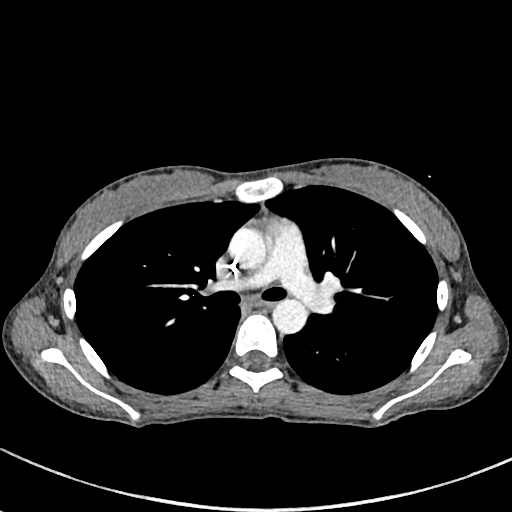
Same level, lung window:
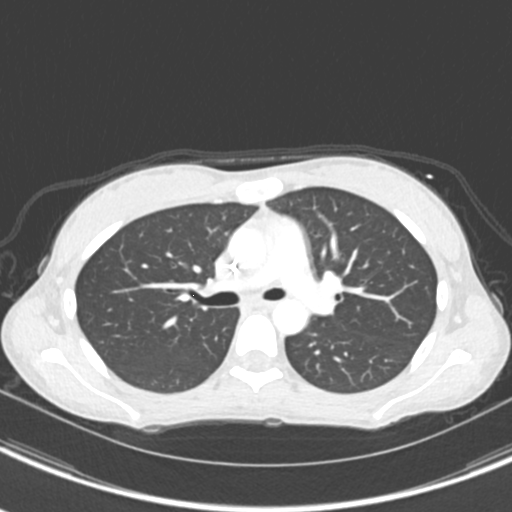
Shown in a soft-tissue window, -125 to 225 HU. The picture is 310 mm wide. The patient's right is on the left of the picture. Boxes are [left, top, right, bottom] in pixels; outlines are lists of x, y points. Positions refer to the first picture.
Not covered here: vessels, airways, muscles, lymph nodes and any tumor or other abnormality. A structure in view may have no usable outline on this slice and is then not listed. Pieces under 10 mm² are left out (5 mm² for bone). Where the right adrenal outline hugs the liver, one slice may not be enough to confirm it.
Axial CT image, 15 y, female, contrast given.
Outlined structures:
Right breast: outline 182,171 204,173 215,180 208,187 154,197 127,208 100,227 67,261 58,261 58,249 64,233 77,212 91,199 112,186 133,178
Right lung: outline 199,202 238,202 254,204 258,208 229,236 227,246 213,263 214,276 209,277 204,285 170,281 145,283 143,287 182,288 204,297 218,292 234,292 238,296 235,305 239,309 235,332 221,364 202,383 176,393 141,389 123,381 109,369 82,332 76,318 74,285 84,263 129,222 157,210 with a hole 184,291 191,298 182,302 177,297 with a hole 174,316 176,322 165,328 163,325
Spinal canal: [243, 352, 267, 370]
Esophagus: [249, 294, 275, 308]
Left lung: outline 307,186 346,190 382,206 425,249 437,273 437,312 431,328 399,374 366,391 333,393 316,387 294,370 284,351 284,339 300,331 313,314 325,316 334,311 337,294 351,292 387,302 392,297 364,293 362,287 346,287 328,269 320,279 314,276 304,232 293,219 278,211 280,195 with a hole 332,235 336,237 335,258 329,244 with a hole 354,250 356,256 346,274 344,272
Left breast: outline 338,163 356,163 380,168 405,178 424,190 437,202 453,223 461,245 458,258 455,261 447,260 422,219 411,208 385,190 310,170 313,166
Bones: outline 50,348 58,349 62,353 67,362 85,382 100,392 118,399 126,404 136,412 138,416 134,419 119,404 92,391 84,385 64,365 56,362 46,361 41,356 41,353 44,350; [63, 289, 75, 318]; outline 81,339 84,340 92,348 101,360 105,367 108,376 107,377 100,373 89,362 81,348; outline 117,222 121,223 117,229 87,257 82,258 82,254 88,244 100,232; outline 234,366 238,366 246,371 255,373 264,372 272,368 277,368 282,375 279,378 273,379 263,384 255,392 249,384 238,377 233,376 229,372; [236, 178, 281, 201]; [236, 314, 276, 356]; outline 456,349 460,349 467,352 471,357 464,363 452,364 448,366 428,385 417,393 393,403 384,411 378,419 374,416 374,414 389,401 416,390 431,379 446,362 450,354; outline 395,210 407,216 421,230 424,235 425,242 420,241 409,230 396,215; outline 432,333 435,333 435,339 431,349 423,361 414,370 412,370 412,360 417,350 424,340; [437, 281, 448, 309]
Skin surface: outline 329,157 365,159 395,168 430,191 455,220 473,270 510,330 510,354 490,383 469,401 448,409 414,413 373,427 294,423 280,419 198,419 162,425 127,425 85,417 57,405 20,374 1,348 2,321 43,272 68,219 104,186 135,172 168,165 196,165 240,172